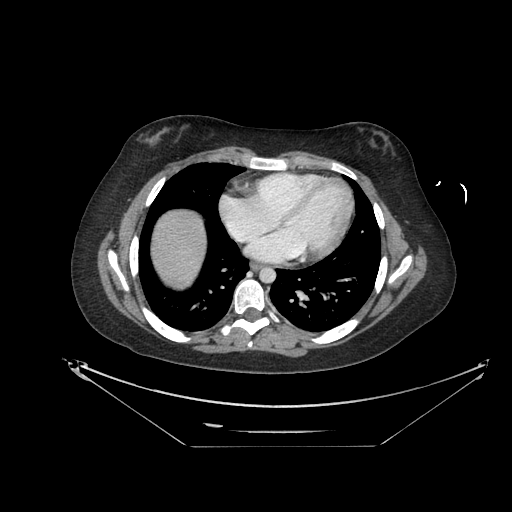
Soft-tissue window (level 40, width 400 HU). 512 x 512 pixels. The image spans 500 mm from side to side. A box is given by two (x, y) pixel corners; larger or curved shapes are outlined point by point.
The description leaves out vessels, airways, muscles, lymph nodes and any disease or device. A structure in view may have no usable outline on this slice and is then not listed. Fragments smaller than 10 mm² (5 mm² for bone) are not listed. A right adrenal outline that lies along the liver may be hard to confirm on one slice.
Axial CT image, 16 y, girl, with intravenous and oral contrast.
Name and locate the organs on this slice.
- Right breast: outline (180, 115) (202, 116) (236, 124) (240, 128) (239, 137) (232, 144) (204, 149) (167, 161) (149, 170) (131, 171) (114, 164) (133, 133) (156, 120); area 41.8 cm²
- Right lung: outline (203, 162) (230, 164) (242, 169) (225, 183) (217, 200) (217, 213) (227, 235) (247, 261) (248, 268) (234, 285) (229, 306) (218, 320) (204, 329) (180, 329) (162, 320) (146, 298) (139, 272) (140, 236) (148, 211) (166, 182) (188, 166) with a hole (172, 207) (198, 210) (206, 219) (208, 231) (208, 253) (200, 276) (189, 290) (180, 293) (164, 288) (157, 280) (148, 250) (155, 220) with a hole (222, 267) (226, 267) (228, 269) (225, 272) (221, 272) (220, 270) with a hole (197, 301) (200, 307) (191, 311) (189, 308); area 85.5 cm²
- Liver: outline (174, 209) (187, 209) (200, 214) (206, 235) (205, 255) (197, 275) (189, 286) (181, 289) (174, 289) (162, 280) (154, 267) (150, 253) (152, 232) (157, 221) (164, 213); area 34.7 cm²
- Heart: outline (249, 171) (318, 172) (340, 177) (351, 189) (354, 200) (351, 222) (341, 242) (321, 259) (295, 269) (275, 267) (243, 255) (225, 227) (218, 206) (228, 183); area 102.5 cm²
- Vertebral canal: (244, 307)-(260, 321)
- Esophagus: (250, 262)-(261, 271)
- Left lung: outline (354, 183) (369, 201) (379, 230) (379, 264) (375, 280) (367, 298) (347, 319) (331, 323) (328, 329) (310, 330) (304, 322) (297, 325) (278, 310) (272, 301) (272, 285) (279, 270) (303, 270) (313, 266) (342, 243) (356, 217) with a hole (350, 275) (354, 275) (358, 282) (333, 280) with a hole (295, 289) (302, 289) (309, 296) (306, 309) (297, 304) with a hole (319, 291) (334, 291) (336, 295) (324, 302) with a hole (291, 297) (294, 298) (291, 304) (288, 301); area 67.4 cm²
- Left breast: outline (353, 122) (380, 126) (400, 140) (409, 152) (414, 168) (413, 176) (407, 184) (396, 189) (380, 188) (356, 167) (311, 152) (303, 143) (304, 135) (309, 130); area 43.5 cm²
- Bone: outline (110, 251) (112, 251) (116, 255) (117, 266) (124, 277) (128, 288) (127, 289) (124, 288) (119, 276) (110, 264) (108, 259) (108, 254); (129, 237)-(137, 274); outline (144, 309) (152, 313) (163, 323) (177, 330) (184, 337) (189, 339) (186, 341) (174, 341) (162, 335) (147, 320) (143, 311); outline (162, 178) (164, 179) (163, 184) (152, 201) (147, 205) (146, 200) (148, 195) (152, 188); (222, 326)-(229, 335); outline (262, 318) (266, 318) (269, 321) (269, 323) (259, 328) (252, 334) (248, 333) (243, 328) (232, 325) (235, 321) (239, 319) (254, 322); (234, 280)-(263, 313); (248, 342)-(252, 346); (250, 158)-(286, 169); (270, 313)-(277, 321); outline (350, 320) (356, 322) (355, 326) (352, 330) (340, 338) (327, 343) (318, 343) (314, 341) (316, 338) (321, 337) (327, 331); outline (332, 164) (338, 164) (347, 168) (355, 175) (355, 178) (335, 169) (332, 169); (374, 204)-(384, 227); outline (384, 257) (387, 261) (386, 274) (381, 288) (379, 291) (377, 291) (375, 286) (376, 278) (378, 275) (380, 262); outline (407, 256) (411, 257) (411, 261) (407, 269) (390, 282) (390, 276) (400, 267) (402, 261)
- Body surface (skin): outline (180, 114) (210, 116) (254, 128) (309, 130) (347, 122) (370, 122) (390, 131) (409, 151) (419, 184) (449, 240) (455, 263) (455, 285) (448, 303) (430, 321) (387, 351) (354, 365) (310, 373) (236, 373) (179, 365) (140, 355) (101, 335) (82, 314) (72, 288) (70, 262) (82, 215) (127, 139) (150, 122)